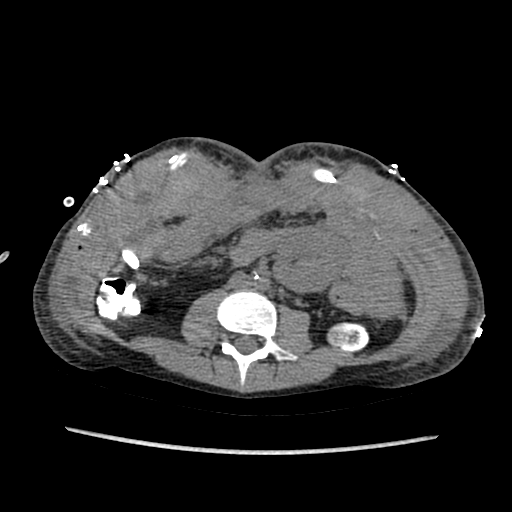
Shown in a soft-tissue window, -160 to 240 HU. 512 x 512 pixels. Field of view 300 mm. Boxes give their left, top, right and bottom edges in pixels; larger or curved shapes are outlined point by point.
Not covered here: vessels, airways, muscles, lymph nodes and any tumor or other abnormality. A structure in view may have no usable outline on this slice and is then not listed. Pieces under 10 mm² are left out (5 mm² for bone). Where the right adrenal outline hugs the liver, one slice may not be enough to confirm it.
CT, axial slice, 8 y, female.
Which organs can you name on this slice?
Large intestine and small intestine.
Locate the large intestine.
At left=95, top=275, right=142, bottom=321; left=326, top=321, right=369, bottom=351.
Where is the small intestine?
Outline (249, 186) (314, 194) (361, 217) (384, 240) (399, 262) (405, 309) (397, 315) (381, 318) (348, 313) (329, 301) (326, 287) (300, 293) (282, 285) (272, 274) (270, 254) (238, 267) (232, 262) (230, 251) (239, 239) (240, 226) (220, 235) (211, 246) (176, 263) (154, 259) (142, 263) (132, 248) (139, 237) (153, 228) (184, 220) (226, 194).
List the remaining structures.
- Bones: outline (240, 292) (251, 292) (262, 296) (273, 306) (275, 329) (270, 338) (278, 347) (296, 357) (295, 359) (279, 361) (271, 352) (268, 352) (265, 357) (249, 363) (243, 381) (237, 361) (231, 354) (222, 351) (222, 344) (226, 342) (240, 354) (249, 355) (261, 349) (266, 344) (267, 339) (258, 333) (243, 333) (227, 329) (218, 319) (218, 309) (221, 303) (231, 295)
- Skin surface: outline (182, 136) (218, 140) (251, 156) (266, 156) (300, 142) (340, 144) (368, 154) (405, 185) (413, 187) (455, 231) (479, 275) (483, 291) (483, 322) (463, 360) (444, 375) (400, 389) (346, 386) (282, 397) (238, 399) (123, 369) (86, 371) (61, 359) (42, 336) (32, 306) (36, 279) (56, 235) (80, 209) (91, 190) (97, 184) (107, 182) (104, 175) (117, 162) (159, 142)